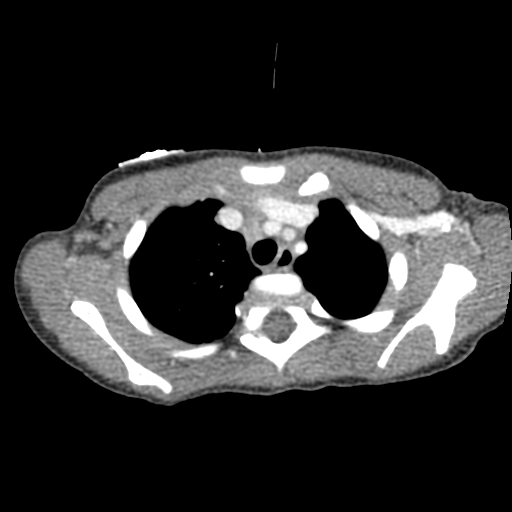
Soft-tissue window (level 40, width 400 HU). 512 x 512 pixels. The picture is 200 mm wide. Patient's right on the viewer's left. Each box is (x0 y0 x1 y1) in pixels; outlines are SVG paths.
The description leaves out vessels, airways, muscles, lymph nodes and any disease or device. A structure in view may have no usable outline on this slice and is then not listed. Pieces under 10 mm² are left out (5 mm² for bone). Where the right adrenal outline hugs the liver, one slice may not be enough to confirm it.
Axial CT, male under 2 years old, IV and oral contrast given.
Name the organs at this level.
Spinal canal, right lung, left lung and esophagus.
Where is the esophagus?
At (274 244 294 272).
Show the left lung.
Outline M329 199L342 205L359 229L380 247L385 259L387 277L383 290L371 310L359 317L339 318L328 312L305 287L294 268L296 260L308 250L306 232L320 214V203Z.
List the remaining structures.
- Spinal canal: (263 308 294 340)
- Right lung: outline M206 200L219 203L213 221L243 239V248L257 272L247 282L241 298L233 304L235 318L231 326L219 337L197 342L161 329L144 314L134 296L130 270L147 232L159 217L173 208L184 210Z
- Skeleton: outline M76 300L86 301L92 304L102 317L109 334L123 351L135 362L165 380L170 385L171 389L168 392H165L154 384L134 383L129 378L128 370L117 352L85 321L72 311V303Z; (117 288 151 334); (123 220 145 257); (174 346 215 357); (240 166 284 184); outline M288 306L302 308L315 325L326 330L296 350L279 368L271 360L245 346L240 338L244 334L250 333L256 338L261 335L273 343H283L298 325L286 309Z; (245 306 269 330); (255 274 300 295); (299 172 328 195); (311 300 328 317); (347 310 393 332); (349 205 379 238); outline M448 263L466 268L471 272L476 283L474 288L463 296L455 306L454 327L446 350L442 353L436 351L434 333L427 324L423 323L415 326L403 336L394 347L384 366L380 367L378 361L385 349L404 325L426 303L442 276L444 266Z; (389 252 407 290)
- Outer skin contour: outline M301 146L347 147L398 156L422 166L455 188L510 211L507 215L511 229V282L507 303L510 308L461 361L431 375L388 384L267 395L218 394L174 404H157L97 384L55 355L30 328L15 292V269L20 253L35 236L69 222L98 181L113 168L157 150H268Z